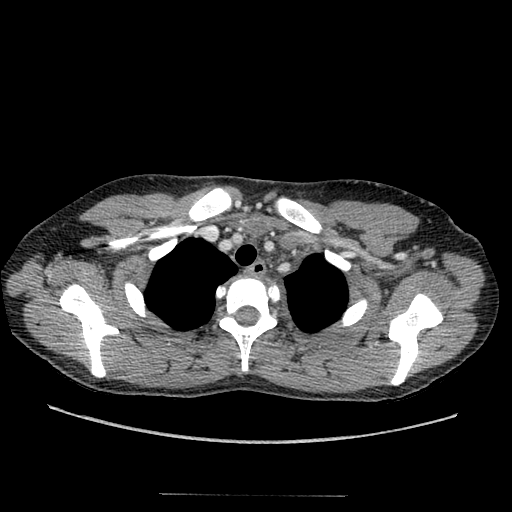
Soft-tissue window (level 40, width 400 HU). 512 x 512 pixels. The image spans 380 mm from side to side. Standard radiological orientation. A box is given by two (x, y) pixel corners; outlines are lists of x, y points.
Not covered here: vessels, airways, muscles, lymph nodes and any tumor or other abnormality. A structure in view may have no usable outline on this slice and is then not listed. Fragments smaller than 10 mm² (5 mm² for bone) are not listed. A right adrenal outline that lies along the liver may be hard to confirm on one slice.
Pediatric CT, axial slice, male aged 15, with intravenous and oral contrast.
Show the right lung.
Outline (189, 238) (198, 238) (210, 244) (237, 269) (215, 288) (210, 317) (196, 327) (177, 329) (148, 306) (145, 294) (158, 261).
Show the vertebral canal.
Outline (245, 305) (250, 305) (254, 307) (259, 314) (258, 319) (252, 324) (243, 323) (235, 317) (235, 312).
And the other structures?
Left lung: outline (313, 254) (318, 254) (341, 273) (347, 287) (347, 301) (334, 321) (316, 331) (305, 331) (297, 325) (290, 312) (288, 290) (284, 280) (288, 275) (297, 271) (302, 263)
Esophagus: outline (257, 260) (261, 260) (265, 264) (266, 269) (263, 275) (260, 277) (246, 276) (244, 270)
Bone: outline (75, 284) (82, 287) (100, 309) (104, 322) (116, 328) (118, 331) (116, 334) (104, 335) (100, 341) (99, 351) (102, 365) (105, 370) (105, 374) (102, 376) (97, 376) (91, 371) (91, 357) (84, 341) (81, 321) (75, 314) (64, 310) (59, 303) (63, 293); outline (127, 283) (132, 284) (136, 287) (142, 295) (144, 305) (143, 316) (136, 313) (129, 304) (125, 292) (125, 285); outline (173, 239) (177, 241) (168, 252) (157, 259) (150, 259) (148, 255) (152, 248) (160, 246); outline (216, 188) (220, 188) (228, 194) (230, 198) (229, 206) (218, 214) (203, 220) (196, 221) (192, 219) (189, 214) (191, 207) (200, 198); (216, 287)-(225, 297); outline (247, 278) (258, 280) (264, 286) (266, 295) (269, 288) (276, 286) (279, 297) (274, 300) (269, 295) (267, 296) (268, 313) (276, 321) (276, 324) (272, 328) (262, 332) (252, 342) (247, 359) (247, 369) (243, 370) (240, 347) (232, 334) (220, 326) (220, 320) (224, 317) (230, 317) (242, 327) (250, 327) (257, 323) (261, 314) (254, 306) (245, 304) (231, 313) (228, 312) (226, 307) (226, 297) (230, 286) (239, 279); outline (282, 198) (298, 203) (307, 210) (319, 223) (319, 231) (317, 233) (310, 232) (286, 219) (278, 209) (278, 201); outline (326, 250) (341, 256) (349, 263) (350, 267) (347, 270) (344, 270) (330, 262) (325, 256) (324, 252); outline (361, 300) (364, 300) (366, 303) (366, 308) (361, 317) (356, 322) (350, 325) (344, 325) (343, 317) (346, 311) (351, 306); outline (418, 294) (423, 294) (431, 301) (441, 314) (442, 319) (438, 324) (432, 327) (426, 327) (418, 332) (416, 336) (418, 344) (416, 358) (404, 379) (400, 383) (393, 384) (391, 380) (399, 364) (401, 346) (388, 335) (390, 323) (394, 318) (408, 309)
Body surface (skin): outline (142, 174) (237, 176) (285, 182) (352, 179) (386, 184) (409, 192) (440, 208) (482, 247) (498, 291) (493, 325) (480, 347) (460, 365) (427, 387) (400, 399) (372, 403) (323, 402) (249, 390) (174, 399) (112, 395) (83, 387) (37, 357) (14, 334) (2, 297) (1, 269) (24, 236) (39, 223) (103, 184)